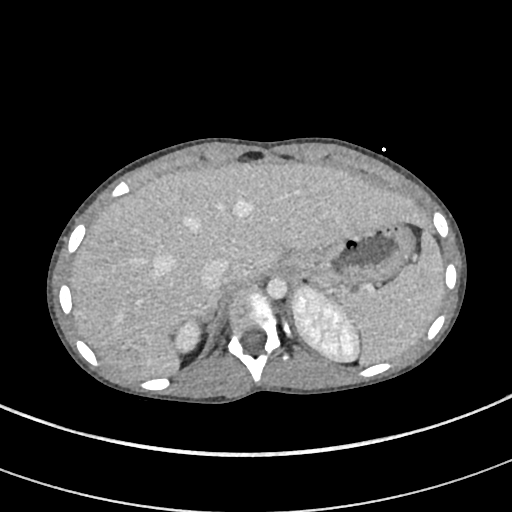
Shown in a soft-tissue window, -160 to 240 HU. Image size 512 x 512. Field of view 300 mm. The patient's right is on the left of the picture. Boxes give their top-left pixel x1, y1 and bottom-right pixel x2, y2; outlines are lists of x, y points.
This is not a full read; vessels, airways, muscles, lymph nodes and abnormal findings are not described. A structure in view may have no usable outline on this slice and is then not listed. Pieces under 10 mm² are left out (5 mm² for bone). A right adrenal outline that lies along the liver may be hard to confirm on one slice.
CT, axial slice, 7 y, male, with contrast.
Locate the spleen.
Outline [424, 231, 437, 244, 443, 265, 443, 293, 437, 313, 427, 330, 409, 347, 386, 359, 361, 364, 360, 331, 336, 295, 376, 290, 389, 283, 406, 265, 416, 264, 421, 254]; about 24.1 cm² on this slice.
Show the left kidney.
Outline [301, 285, 310, 286, 327, 295, 338, 303, 349, 316, 358, 334, 359, 350, 355, 359, 352, 361, 333, 360, 319, 353, 303, 340, 296, 328, 292, 309, 294, 291]; about 12.2 cm² on this slice.
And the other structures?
Liver: outline [256, 164, 315, 165, 347, 174, 410, 200, 427, 215, 435, 231, 410, 222, 393, 222, 365, 229, 318, 248, 288, 248, 269, 267, 223, 285, 213, 308, 186, 319, 169, 333, 169, 341, 178, 357, 178, 368, 174, 373, 141, 376, 111, 365, 93, 349, 82, 333, 71, 297, 74, 259, 93, 223, 113, 204, 161, 176]; about 130.9 cm² on this slice
Right kidney: x1=174 y1=320 x2=200 y2=352; about 2.3 cm² on this slice
Right adrenal gland: x1=201 y1=309 x2=215 y2=333
Spinal canal: x1=242 y1=328 x2=265 y2=350
Esophagus: x1=284 y1=253 x2=313 y2=269; about 1.3 cm² on this slice
Left adrenal gland: x1=306 y1=278 x2=321 y2=288
Stomach: outline [387, 225, 404, 226, 413, 233, 415, 239, 410, 258, 396, 273, 377, 281, 343, 285, 324, 283, 313, 275, 312, 267, 318, 252, 355, 235]; about 15.2 cm² on this slice
Skeleton: x1=59 y1=286 x2=71 y2=313; outline [79, 225, 82, 225, 85, 231, 78, 246, 71, 252, 68, 249, 69, 239, 72, 232]; x1=77 y1=341 x2=97 y2=365; x1=112 y1=182 x2=128 y2=196; x1=142 y1=378 x2=168 y2=390; outline [234, 336, 237, 338, 242, 348, 243, 354, 248, 355, 255, 360, 261, 355, 266, 356, 266, 360, 258, 380, 254, 379, 246, 365, 229, 350, 228, 345]; outline [256, 294, 258, 294, 261, 298, 264, 298, 264, 301, 267, 304, 271, 315, 275, 321, 275, 329, 279, 345, 269, 352, 265, 348, 265, 344, 267, 341, 267, 333, 261, 324, 257, 321, 256, 315, 253, 313, 255, 309, 252, 304, 253, 301, 251, 296]; x1=361 y1=363 x2=389 y2=376; x1=428 y1=316 x2=444 y2=339; x1=433 y1=213 x2=448 y2=236; x1=445 y1=264 x2=456 y2=288
Outer skin contour: outline [204, 138, 262, 142, 332, 138, 382, 154, 417, 177, 451, 214, 465, 251, 463, 300, 441, 343, 412, 369, 371, 385, 309, 394, 262, 391, 222, 403, 144, 399, 114, 389, 84, 370, 62, 343, 48, 309, 48, 269, 60, 235, 81, 204, 118, 170, 152, 152]